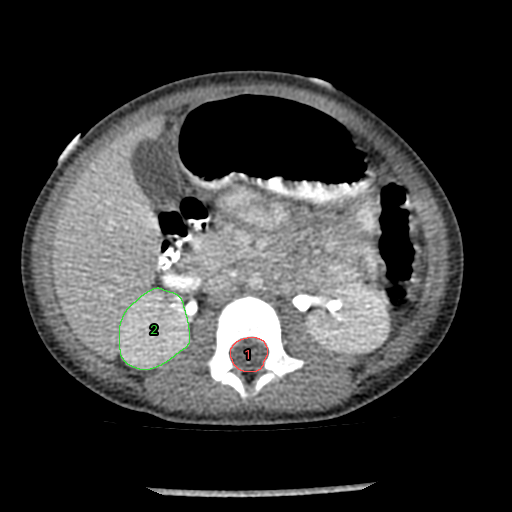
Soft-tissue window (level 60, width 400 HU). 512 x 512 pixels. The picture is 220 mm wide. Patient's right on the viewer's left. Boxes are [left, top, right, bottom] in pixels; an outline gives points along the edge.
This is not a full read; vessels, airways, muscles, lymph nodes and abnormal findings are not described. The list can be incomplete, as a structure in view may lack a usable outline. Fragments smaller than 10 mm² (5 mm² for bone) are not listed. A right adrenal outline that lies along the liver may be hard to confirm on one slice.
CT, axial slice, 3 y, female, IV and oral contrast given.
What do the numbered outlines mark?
1: vertebral canal
2: right kidney
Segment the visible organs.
Vertebral canal: outline 247,337 259,338 264,341 267,347 267,355 263,362 263,365 260,369 256,371 243,371 238,369 233,364 230,357 230,348 232,345 236,341
Liver: outline 160,114 163,114 163,119 159,132 137,140 128,157 133,180 150,203 155,216 158,238 155,271 151,283 122,309 115,331 115,357 105,359 74,334 60,306 53,269 56,227 68,195 96,156 122,134
Gallbladder: outline 148,137 161,140 166,145 175,162 180,192 177,198 166,206 157,206 150,200 136,181 132,171 130,162 132,151 140,140
Stomach: outline 242,92 291,98 340,120 365,145 373,159 375,174 367,190 344,203 320,205 291,199 240,179 232,179 216,191 207,191 194,183 183,172 177,159 176,131 181,118 199,102
Pancreas: outline 222,225 236,241 245,246 246,252 230,265 209,274 194,254 193,245 196,240 218,229
Duodenum: outline 187,257 195,260 199,266 203,275 203,281 201,284 190,293 183,293 165,287 161,282 161,275 173,269 184,258
Small bowel: outline 231,183 322,208 353,203 375,185 373,254 376,287 363,282 344,282 291,294 270,287 267,272 271,252 264,238 251,229 232,226 216,213 216,198
Large bowel: outline 188,193 197,194 209,205 212,215 210,228 207,233 198,235 191,241 172,267 158,273 160,231 157,212 173,206 183,195; outline 389,179 400,180 409,189 423,258 415,303 401,312 394,311 382,293 381,268 375,240 377,190 382,182
Right kidney: outline 157,287 173,292 181,298 188,322 189,343 161,365 139,369 127,364 120,355 119,325 126,309 141,295
Left kidney: outline 352,285 363,287 377,295 384,303 390,319 390,330 386,341 376,349 361,354 346,354 329,349 318,341 306,326 306,316 310,312 321,309 334,313 342,307 339,299 322,290
Bone: outline 248,296 257,298 272,308 279,321 284,352 290,358 301,360 303,363 281,376 276,375 257,391 255,388 257,381 270,371 264,366 269,349 258,337 241,337 231,345 228,355 232,364 229,371 241,381 246,394 243,397 229,384 212,377 209,362 216,351 218,319 222,311 233,301
Body surface (skin): outline 232,71 280,72 316,78 366,106 395,130 424,162 447,197 459,227 463,252 461,290 443,339 399,385 341,417 285,425 192,425 165,421 127,409 95,393 58,363 40,338 26,303 21,278 24,230 32,207 65,148 112,111 152,89 197,75